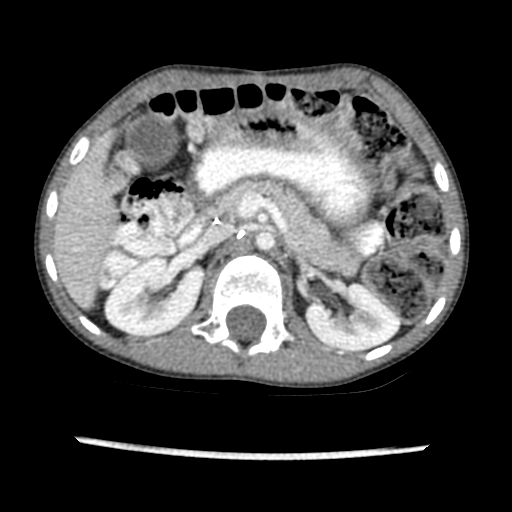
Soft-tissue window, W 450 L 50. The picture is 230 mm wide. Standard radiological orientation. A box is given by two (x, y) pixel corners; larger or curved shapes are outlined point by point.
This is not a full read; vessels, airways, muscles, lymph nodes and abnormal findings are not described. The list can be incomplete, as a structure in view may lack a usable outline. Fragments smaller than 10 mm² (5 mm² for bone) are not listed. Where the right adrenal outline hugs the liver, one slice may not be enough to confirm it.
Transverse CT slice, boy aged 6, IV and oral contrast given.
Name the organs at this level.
Vertebral canal, liver, gallbladder, stomach, pancreas, duodenum, small bowel, large bowel, right kidney and left kidney.
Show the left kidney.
Outline (351, 283) (366, 288) (399, 318) (399, 327) (392, 336) (382, 343) (359, 351) (327, 345) (315, 335) (305, 317) (307, 300) (312, 296) (317, 297) (336, 316) (348, 315) (351, 306) (342, 297) (342, 291).
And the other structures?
Vertebral canal: (226, 306)-(264, 338)
Liver: outline (112, 128) (114, 136) (104, 179) (117, 209) (117, 219) (99, 263) (91, 307) (84, 309) (73, 300) (58, 272) (54, 247) (58, 209) (69, 178) (99, 136)
Gallbladder: (126, 115)-(178, 166)
Stomach: outline (267, 108) (285, 110) (316, 122) (338, 136) (361, 158) (371, 176) (373, 191) (369, 209) (360, 221) (343, 228) (328, 223) (293, 186) (270, 175) (240, 179) (210, 199) (203, 199) (195, 192) (192, 185) (194, 168) (210, 134) (234, 117)
Pancreas: outline (254, 180) (271, 182) (289, 191) (330, 240) (355, 256) (357, 259) (355, 272) (351, 275) (343, 275) (327, 271) (302, 258) (291, 243) (278, 207) (259, 191) (249, 190) (241, 193) (236, 203) (239, 220) (237, 222) (224, 220) (218, 212) (219, 199) (237, 184)
Duodenum: outline (204, 208) (213, 209) (215, 212) (214, 217) (208, 223) (204, 231) (195, 243) (185, 249) (179, 249) (175, 242) (177, 236) (193, 219) (195, 213) (198, 210)
Small bowel: (341, 219)-(383, 259)
Large bowel: outline (119, 150) (144, 173) (165, 172) (177, 177) (191, 196) (192, 212) (171, 239) (177, 249) (175, 253) (154, 255) (139, 261) (109, 289) (100, 291) (97, 288) (100, 269) (118, 228) (123, 201) (111, 191) (106, 178) (108, 163); outline (251, 81) (282, 81) (305, 87) (359, 92) (378, 103) (409, 138) (416, 155) (426, 167) (425, 179) (443, 200) (447, 216) (443, 274) (421, 319) (413, 324) (405, 323) (402, 316) (362, 277) (363, 267) (386, 241) (382, 215) (387, 196) (378, 174) (336, 129) (318, 119) (268, 105) (220, 121) (198, 145) (186, 133) (182, 118) (150, 113) (145, 107) (151, 95) (165, 90)
Right kidney: outline (156, 257) (166, 260) (160, 282) (171, 292) (189, 269) (194, 266) (202, 268) (203, 283) (193, 309) (175, 327) (156, 335) (136, 336) (114, 327) (104, 311) (109, 293) (135, 267)
Bone: (45, 255)-(57, 280); (46, 191)-(57, 217); (70, 137)-(88, 164); (80, 316)-(100, 334); outline (249, 255) (261, 258) (276, 273) (281, 286) (281, 310) (284, 315) (282, 323) (292, 339) (283, 339) (275, 351) (254, 354) (248, 352) (260, 342) (267, 321) (265, 314) (250, 304) (232, 307) (225, 317) (228, 330) (226, 338) (236, 345) (237, 351) (221, 341) (210, 343) (203, 335) (194, 333) (191, 329) (211, 316) (213, 291) (220, 272) (230, 261); (365, 345)-(391, 360); (425, 297)-(445, 323); (434, 163)-(448, 191); (450, 228)-(460, 254)
Body surface (skin): outline (333, 63) (371, 68) (399, 86) (429, 123) (455, 170) (467, 214) (467, 270) (453, 309) (433, 336) (408, 357) (384, 370) (344, 385) (315, 389) (163, 377) (106, 357) (77, 338) (57, 316) (40, 283) (34, 254) (34, 230) (38, 203) (48, 174) (66, 143) (82, 124) (127, 84) (163, 66) (191, 64) (272, 72)